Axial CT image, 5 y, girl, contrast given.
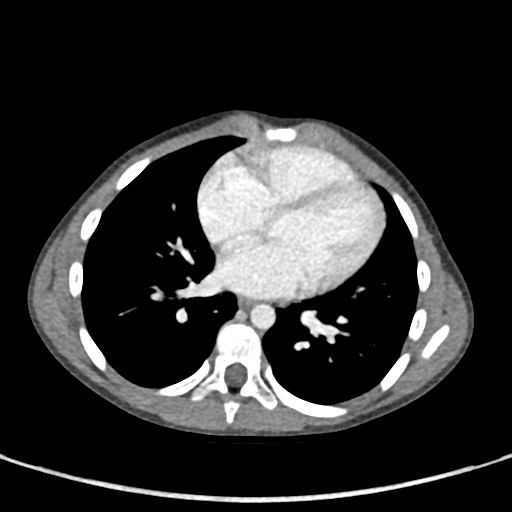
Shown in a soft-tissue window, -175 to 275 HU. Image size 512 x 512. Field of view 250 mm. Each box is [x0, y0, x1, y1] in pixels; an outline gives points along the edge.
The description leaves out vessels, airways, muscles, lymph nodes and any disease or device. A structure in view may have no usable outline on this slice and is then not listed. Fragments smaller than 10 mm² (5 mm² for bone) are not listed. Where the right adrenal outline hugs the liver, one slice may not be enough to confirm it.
Anatomy:
- Vertebral canal: outline 232,364 238,364 242,366 246,371 245,382 237,387 228,385 224,379 225,371
- Right lung: outline 225,136 239,138 241,142 223,152 206,169 195,192 197,221 213,253 211,268 197,281 187,275 184,278 186,285 176,287 170,293 156,283 145,287 151,290 147,297 158,304 172,301 179,304 191,298 221,298 231,294 235,297 233,314 217,328 211,350 190,375 159,387 135,383 106,358 86,324 82,287 84,259 90,239 106,209 151,164 199,142 with a hole 177,235 190,247 196,260 194,266 178,254 171,256 167,253 169,249 164,240 174,241 with a hole 140,299 146,301 144,306 121,317 116,315 137,305 with a hole 180,305 186,307 190,318 188,324 175,321 173,314; area 55.1 cm²
- Left lung: outline 382,193 393,201 407,227 415,255 417,294 409,328 393,364 374,385 362,393 332,403 309,401 289,391 276,378 262,341 277,321 278,310 317,298 331,298 343,292 367,270 388,227 388,212 with a hole 358,283 367,289 354,301 348,295 with a hole 310,307 315,307 318,316 326,323 332,323 339,313 345,315 350,323 342,328 352,336 339,336 333,346 322,337 312,338 298,319 299,312 with a hole 298,339 309,339 312,346 296,352 291,346; area 34.4 cm²
- Heart: outline 260,143 299,144 328,152 358,173 381,202 384,224 372,251 349,276 321,293 292,300 262,299 237,293 221,279 215,252 199,214 199,188 207,172 221,157 237,148; area 54.8 cm²
- Esophagus: [238, 297, 256, 309]
- Bone: [69, 262, 82, 296]; [80, 209, 100, 239]; outline 82,328 87,332 101,352 105,361 105,366 103,369 99,368 92,361 85,350 80,338 80,330; [116, 158, 149, 189]; outline 225,326 232,329 235,326 244,326 259,341 259,377 276,401 273,408 265,407 252,395 244,396 240,393 247,381 248,373 247,368 239,361 225,367 223,381 227,390 224,393 213,389 201,400 195,402 191,400 191,397 196,384 177,395 164,395 159,392 188,378 207,361 209,368 200,380 203,383 214,372 216,358 220,354 218,337; [224, 401, 238, 422]; outline 268,366 276,382 290,394 312,404 341,408 345,410 345,412 340,415 332,417 319,417 304,414 286,405 277,396 272,385 265,375 265,371; [266, 128, 295, 141]; outline 404,354 408,354 409,359 403,371 398,378 388,388 384,390 381,385 382,380 395,363; [394, 194, 417, 237]; [409, 309, 426, 340]; [417, 261, 430, 291]; [422, 325, 448, 358]
- Body surface (skin): outline 228,110 318,118 338,124 377,148 417,191 465,281 473,310 471,337 463,355 452,370 426,393 374,420 332,433 293,437 202,435 162,427 128,413 79,381 46,347 30,316 28,287 36,260 62,217 110,164 133,147 171,127